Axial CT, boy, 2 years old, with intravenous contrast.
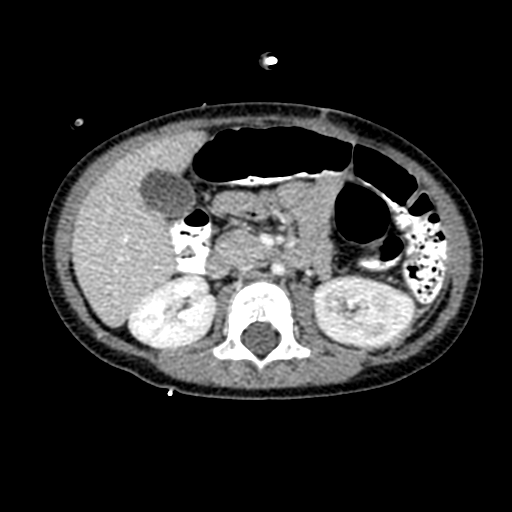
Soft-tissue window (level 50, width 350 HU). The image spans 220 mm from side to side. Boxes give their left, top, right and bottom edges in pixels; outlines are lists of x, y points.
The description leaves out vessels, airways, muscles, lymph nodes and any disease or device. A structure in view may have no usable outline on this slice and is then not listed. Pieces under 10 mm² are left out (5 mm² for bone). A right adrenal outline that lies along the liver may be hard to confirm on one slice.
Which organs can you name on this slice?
Vertebral canal, liver, gallbladder, pancreas, duodenum, small bowel, large bowel, right kidney and left kidney.
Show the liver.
Outline (187, 130) (204, 130) (207, 136) (192, 153) (184, 170) (180, 173) (155, 165) (146, 169) (136, 183) (142, 206) (150, 215) (165, 222) (172, 253) (172, 273) (145, 290) (130, 307) (125, 321) (111, 328) (91, 307) (74, 272) (71, 236) (76, 214) (92, 183) (114, 161) (151, 139).
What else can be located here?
Vertebral canal: left=244, top=322, right=276, bottom=353
Gallbladder: left=138, top=168, right=194, bottom=217
Pancreas: left=214, top=229, right=258, bottom=250
Duodenum: outline (260, 245) (267, 245) (279, 249) (300, 248) (309, 258) (309, 267) (305, 270) (300, 270) (280, 258) (273, 256) (246, 268) (233, 267) (222, 278) (213, 279) (209, 277) (207, 264) (213, 255) (221, 252) (243, 250)
Small bowel: outline (341, 174) (344, 179) (330, 205) (330, 228) (335, 249) (331, 261) (332, 274) (324, 280) (314, 271) (306, 250) (288, 239) (285, 227) (278, 219) (267, 217) (262, 221) (253, 221) (232, 215) (222, 218) (210, 208) (213, 196) (221, 190) (248, 189) (257, 192) (261, 188) (275, 189) (293, 180)
Large bowel: left=168, top=206, right=213, bottom=274; outline (252, 123) (302, 124) (345, 136) (387, 153) (411, 171) (431, 197) (447, 238) (447, 267) (441, 291) (435, 300) (428, 305) (418, 302) (404, 284) (398, 265) (382, 271) (357, 267) (357, 257) (370, 252) (342, 240) (332, 221) (332, 205) (346, 180) (344, 173) (245, 186) (209, 186) (190, 176) (190, 161) (215, 130)
Right kidney: outline (191, 274) (204, 278) (209, 286) (208, 292) (215, 298) (213, 318) (206, 333) (196, 341) (177, 348) (153, 347) (137, 339) (129, 329) (128, 318) (138, 299) (161, 284)
Left kidney: outline (350, 275) (382, 282) (412, 298) (414, 312) (411, 322) (404, 333) (390, 344) (376, 349) (360, 349) (330, 338) (318, 326) (314, 308) (316, 287) (332, 278)
Bone: outline (258, 282) (273, 284) (285, 294) (290, 305) (293, 339) (301, 347) (309, 350) (307, 356) (273, 359) (260, 367) (251, 359) (219, 358) (214, 354) (214, 348) (225, 342) (228, 337) (228, 318) (235, 296) (240, 290) with a hole (257, 318) (261, 321) (270, 321) (282, 335) (279, 345) (261, 362) (240, 342) (239, 337) (241, 331)
Body surface (skin): outline (238, 102) (302, 104) (359, 116) (413, 144) (456, 185) (477, 222) (482, 243) (482, 275) (467, 323) (452, 345) (436, 360) (401, 380) (366, 391) (303, 399) (219, 399) (176, 393) (147, 383) (98, 358) (66, 327) (46, 286) (42, 238) (50, 204) (67, 173) (94, 146) (138, 123) (185, 108)